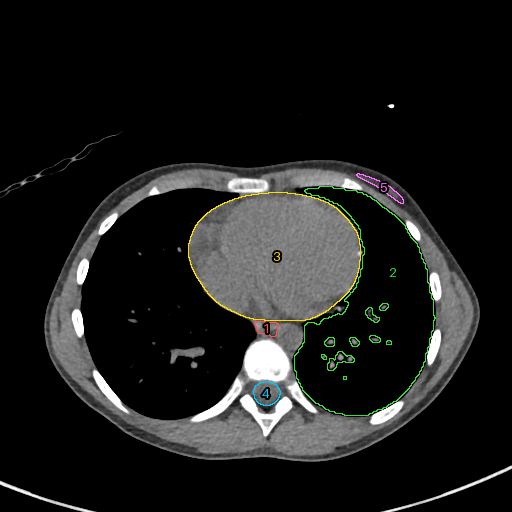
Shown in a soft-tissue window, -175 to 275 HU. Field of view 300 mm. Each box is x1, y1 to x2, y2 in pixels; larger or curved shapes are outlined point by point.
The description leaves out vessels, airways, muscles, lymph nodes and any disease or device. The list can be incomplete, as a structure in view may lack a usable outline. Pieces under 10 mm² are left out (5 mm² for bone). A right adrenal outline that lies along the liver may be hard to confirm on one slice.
CT, axial slice, 14 y, female.
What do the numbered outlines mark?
1: esophagus
2: left lung
3: heart
4: vertebral canal
5: left breast
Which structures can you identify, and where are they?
Right lung: outline [193, 188, 226, 192, 231, 196, 209, 208, 191, 225, 187, 238, 187, 263, 191, 275, 205, 296, 225, 311, 246, 320, 255, 335, 243, 352, 241, 366, 233, 380, 212, 405, 184, 417, 163, 419, 145, 415, 125, 403, 96, 366, 84, 332, 82, 287, 100, 239, 121, 216, 151, 196] with a hole [193, 345, 202, 345, 206, 349, 196, 359, 198, 366, 194, 370, 189, 366, 190, 360, 180, 356, 172, 366, 169, 364, 169, 347]
Heart: outline [268, 192, 302, 194, 328, 202, 349, 220, 359, 238, 359, 268, 353, 285, 328, 310, 310, 319, 253, 319, 231, 311, 207, 293, 190, 264, 190, 236, 207, 212, 234, 198]
Vertebral canal: outline [265, 381, 276, 384, 280, 390, 278, 399, 270, 405, 263, 405, 258, 403, 254, 398, 253, 394, 253, 389, 255, 385]
Esophagus: outline [256, 321, 278, 323, 276, 335, 270, 336, 268, 334, 258, 333, 254, 324, 254, 322]
Left lung: outline [319, 186, 356, 190, 376, 200, 405, 225, 417, 243, 427, 269, 435, 318, 423, 366, 396, 401, 368, 415, 335, 413, 315, 403, 302, 390, 294, 370, 294, 355, 304, 341, 304, 325, 307, 322, 318, 324, 323, 318, 345, 310, 348, 303, 344, 299, 356, 286, 364, 253, 360, 230, 351, 217, 336, 203, 304, 191] with a hole [369, 307, 379, 318, 376, 322, 365, 313] with a hole [339, 351, 354, 360, 338, 362, 329, 370, 329, 359, 334, 360]
Left breast: outline [357, 173, 369, 176, 387, 184, 402, 197, 403, 203, 398, 202, 375, 185, 358, 177, 356, 175]
Bone: x1=71 y1=309 x2=83 y2=336; x1=76 y1=259 x2=88 y2=283; outline [94, 371, 96, 371, 102, 377, 110, 389, 119, 399, 120, 403, 125, 408, 126, 411, 120, 409, 115, 405, 100, 389, 93, 376]; x1=98 y1=213 x2=117 y2=234; x1=150 y1=188 x2=157 y2=194; outline [236, 379, 238, 379, 241, 382, 241, 389, 222, 411, 214, 416, 200, 421, 192, 420, 198, 414, 208, 410, 217, 404, 231, 390]; outline [234, 179, 262, 180, 266, 182, 267, 187, 262, 191, 231, 191, 228, 187, 228, 184, 230, 181]; outline [246, 394, 253, 400, 257, 410, 263, 414, 272, 414, 275, 411, 277, 403, 284, 397, 289, 399, 291, 402, 291, 407, 280, 417, 268, 433, 264, 435, 261, 426, 253, 415, 242, 405, 240, 401, 241, 398]; outline [261, 340, 269, 340, 273, 342, 285, 354, 289, 363, 289, 369, 283, 379, 277, 381, 269, 379, 254, 379, 247, 374, 244, 366, 246, 353, 254, 343]; outline [295, 382, 301, 394, 315, 409, 314, 412, 308, 410, 293, 396, 288, 386, 292, 385]; x1=342 y1=179 x2=360 y2=188; outline [397, 402, 402, 402, 402, 405, 399, 410, 389, 419, 377, 424, 373, 424, 370, 421, 374, 414]; x1=406 y1=222 x2=420 y2=239; x1=427 y1=330 x2=440 y2=363; x1=430 y1=273 x2=441 y2=299
Body surface (skin): outline [316, 159, 358, 164, 396, 182, 419, 206, 469, 281, 479, 307, 478, 324, 469, 348, 442, 390, 418, 414, 386, 437, 349, 455, 322, 461, 189, 457, 133, 437, 85, 403, 56, 369, 46, 346, 44, 321, 60, 271, 82, 228, 102, 201, 133, 177, 169, 164, 200, 162, 265, 166]